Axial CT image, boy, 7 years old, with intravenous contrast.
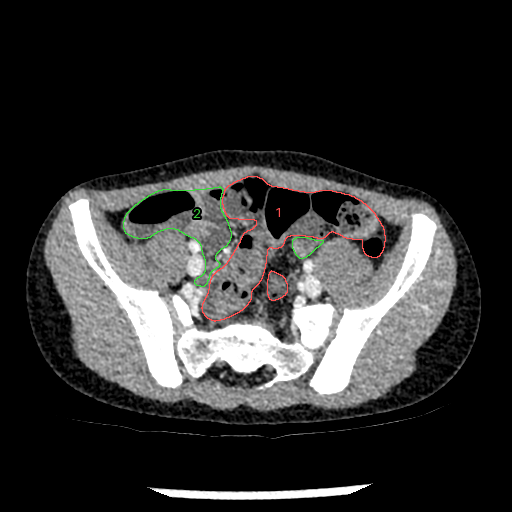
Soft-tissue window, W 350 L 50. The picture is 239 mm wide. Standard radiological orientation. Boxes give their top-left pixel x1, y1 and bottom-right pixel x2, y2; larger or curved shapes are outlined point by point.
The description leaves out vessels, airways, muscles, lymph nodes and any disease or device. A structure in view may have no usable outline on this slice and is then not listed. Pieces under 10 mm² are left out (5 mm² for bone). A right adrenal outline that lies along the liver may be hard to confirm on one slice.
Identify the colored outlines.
1: large bowel
2: small bowel
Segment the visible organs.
- Small bowel: outline [219, 186, 223, 189, 220, 207, 228, 222, 231, 237, 227, 245, 216, 254, 215, 258, 220, 264, 210, 273, 204, 286, 194, 283, 205, 270, 201, 246, 194, 238, 173, 228, 158, 231, 147, 238, 133, 237, 124, 231, 126, 213, 139, 201, 158, 190, 193, 190]; x1=292 y1=237 x2=323 y2=258
- Large bowel: outline [247, 176, 257, 176, 272, 186, 293, 190, 332, 190, 354, 196, 375, 213, 383, 226, 385, 241, 382, 252, 377, 257, 368, 256, 363, 251, 361, 239, 346, 238, 332, 231, 323, 238, 288, 236, 281, 247, 267, 250, 262, 278, 252, 290, 248, 304, 224, 319, 214, 321, 207, 318, 201, 307, 212, 275, 227, 262, 243, 233, 256, 224, 253, 219, 229, 218, 222, 204, 225, 188]; x1=267 y1=270 x2=287 y2=300
- Bone: outline [79, 199, 88, 201, 98, 242, 116, 275, 132, 288, 156, 291, 168, 309, 174, 332, 174, 358, 181, 375, 181, 382, 175, 387, 161, 385, 152, 375, 127, 312, 81, 252, 69, 208]; x1=172 y1=295 x2=192 y2=326; outline [316, 304, 329, 304, 334, 309, 328, 334, 317, 347, 304, 347, 311, 353, 312, 362, 294, 378, 278, 380, 266, 386, 278, 374, 271, 364, 263, 363, 254, 370, 238, 371, 219, 357, 195, 377, 189, 373, 178, 353, 178, 341, 187, 330, 194, 328, 209, 333, 236, 324, 259, 326, 282, 344, 300, 344, 301, 332, 293, 320, 294, 312, 303, 306]; outline [420, 213, 436, 225, 431, 250, 423, 269, 371, 331, 357, 355, 349, 381, 343, 389, 321, 394, 310, 385, 310, 381, 336, 336, 344, 310, 372, 306, 389, 291, 408, 250, 412, 216]
- Body surface (skin): outline [228, 149, 287, 150, 319, 156, 417, 189, 435, 199, 448, 212, 473, 258, 479, 280, 481, 310, 471, 350, 459, 370, 442, 388, 408, 407, 368, 417, 314, 424, 234, 426, 153, 417, 112, 407, 73, 389, 54, 373, 32, 334, 25, 297, 30, 251, 42, 222, 54, 204, 70, 189, 93, 178]